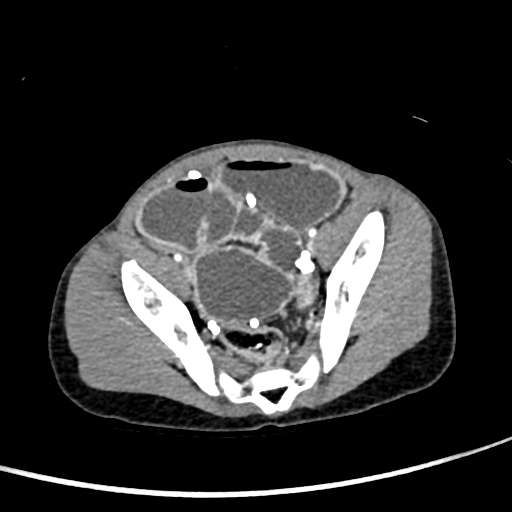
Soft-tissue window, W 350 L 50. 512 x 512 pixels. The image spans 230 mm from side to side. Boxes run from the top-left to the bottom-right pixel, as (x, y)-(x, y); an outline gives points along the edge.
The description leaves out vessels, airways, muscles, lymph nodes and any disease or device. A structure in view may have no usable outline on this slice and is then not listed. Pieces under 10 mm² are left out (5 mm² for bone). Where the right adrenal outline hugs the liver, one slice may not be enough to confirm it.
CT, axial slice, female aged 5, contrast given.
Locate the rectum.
Outline (269, 326) (277, 328) (281, 332) (283, 336) (283, 344) (281, 350) (276, 355) (263, 361) (256, 361) (241, 355) (226, 345) (219, 336) (219, 331) (223, 327) (260, 328).
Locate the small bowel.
Outline (244, 158) (291, 159) (319, 164) (342, 178) (344, 193) (335, 210) (302, 233) (301, 248) (292, 263) (293, 283) (288, 301) (266, 317) (226, 323) (208, 317) (198, 303) (193, 280) (194, 257) (188, 253) (166, 251) (147, 242) (138, 230) (136, 215) (143, 199) (157, 188) (181, 178) (203, 175) (229, 160).
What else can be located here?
- Large bowel: outline (306, 273) (313, 276) (315, 280) (316, 293) (313, 302) (305, 309) (299, 311) (296, 308) (295, 304) (295, 283) (296, 278) (300, 274)
- Bone: outline (130, 260) (134, 260) (186, 307) (197, 335) (206, 346) (214, 383) (219, 392) (217, 395) (211, 395) (199, 386) (175, 353) (130, 306) (121, 277) (122, 265); outline (311, 356) (315, 357) (319, 365) (317, 377) (312, 385) (300, 391) (294, 397) (289, 407) (284, 410) (266, 413) (253, 402) (233, 401) (224, 392) (220, 384) (219, 379) (222, 373) (240, 385) (245, 384) (257, 373) (269, 370) (283, 369) (296, 374) with a hole (284, 385) (288, 388) (277, 404) (273, 404) (259, 394) (262, 390); outline (375, 211) (381, 215) (384, 226) (380, 259) (356, 308) (337, 361) (325, 372) (320, 331) (325, 313) (327, 280) (366, 216)
- Body surface (skin): outline (236, 140) (274, 140) (330, 154) (399, 182) (428, 207) (443, 235) (456, 316) (453, 354) (447, 368) (435, 382) (421, 391) (354, 415) (236, 432) (186, 431) (115, 421) (84, 410) (65, 394) (50, 363) (48, 328) (56, 288) (69, 261) (159, 168) (191, 150)